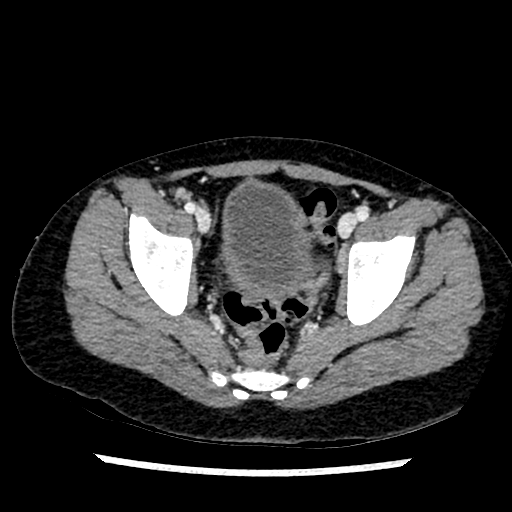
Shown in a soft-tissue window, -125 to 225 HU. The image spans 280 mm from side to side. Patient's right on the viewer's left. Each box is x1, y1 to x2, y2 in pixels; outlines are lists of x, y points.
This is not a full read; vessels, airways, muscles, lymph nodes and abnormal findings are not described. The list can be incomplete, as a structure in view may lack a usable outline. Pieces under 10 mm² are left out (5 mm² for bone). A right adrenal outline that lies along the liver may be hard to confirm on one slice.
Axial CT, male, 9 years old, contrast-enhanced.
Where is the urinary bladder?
Outline [245, 180, 281, 188, 299, 212, 309, 261, 305, 279, 291, 289, 277, 293, 254, 291, 240, 283, 227, 267, 222, 246, 224, 207, 230, 193]; about 23.9 cm² on this slice.
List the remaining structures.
Large intestine: outline [319, 183, 332, 187, 339, 198, 337, 212, 331, 219, 336, 229, 331, 269, 314, 308, 302, 322, 290, 329, 288, 344, 273, 364, 248, 346, 229, 325, 222, 312, 221, 297, 232, 287, 261, 295, 278, 295, 294, 290, 306, 281, 310, 272, 310, 250, 295, 195]; about 22.8 cm² on this slice
Rectum: outline [244, 347, 251, 349, 260, 357, 271, 364, 271, 366, 265, 368, 257, 368, 244, 362, 238, 355, 238, 350]; about 1.2 cm² on this slice
Skeleton: outline [132, 214, 144, 217, 163, 234, 187, 238, 191, 242, 192, 260, 187, 301, 182, 312, 177, 315, 164, 311, 150, 297, 134, 271, 129, 245, 129, 219]; x1=212 y1=372 x2=226 y2=386; x1=232 y1=371 x2=287 y2=390; x1=233 y1=389 x2=248 y2=399; x1=271 y1=391 x2=286 y2=399; x1=297 y1=378 x2=308 y2=388; outline [396, 236, 414, 238, 411, 257, 400, 290, 391, 303, 372, 320, 365, 324, 354, 324, 347, 315, 350, 250, 358, 242, 383, 242]
Outer skin contour: outline [242, 136, 319, 140, 377, 158, 446, 191, 481, 222, 510, 255, 510, 298, 497, 338, 479, 379, 452, 415, 421, 429, 376, 441, 305, 443, 285, 447, 204, 443, 167, 435, 129, 419, 97, 401, 42, 380, 27, 366, 12, 330, 12, 303, 22, 265, 55, 212, 83, 187, 120, 166, 192, 144]